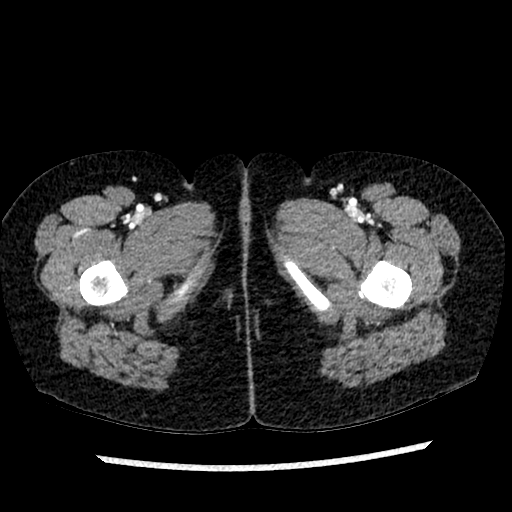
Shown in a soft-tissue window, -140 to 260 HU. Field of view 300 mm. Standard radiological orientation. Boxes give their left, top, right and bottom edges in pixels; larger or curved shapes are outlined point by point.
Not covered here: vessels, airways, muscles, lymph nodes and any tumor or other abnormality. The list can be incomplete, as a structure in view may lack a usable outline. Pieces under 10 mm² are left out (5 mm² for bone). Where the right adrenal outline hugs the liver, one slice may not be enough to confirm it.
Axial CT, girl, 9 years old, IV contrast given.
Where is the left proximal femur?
Outline (379, 261) (391, 264) (403, 270) (411, 280) (411, 290) (408, 297) (397, 307) (381, 305) (370, 300) (365, 295) (362, 297) (359, 294) (362, 284).
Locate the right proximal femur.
Outline (103, 261) (109, 261) (114, 266) (125, 285) (126, 292) (124, 295) (113, 301) (101, 304) (92, 304) (87, 301) (81, 293) (80, 278) (84, 271).
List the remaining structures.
Other bones: left=178, top=284, right=187, bottom=294; outline (287, 261) (293, 262) (314, 287) (327, 299) (329, 302) (327, 308) (320, 310) (310, 301) (288, 271) (285, 265)
Outer skin contour: outline (115, 150) (158, 154) (184, 171) (193, 170) (220, 154) (251, 158) (273, 152) (302, 164) (311, 164) (331, 154) (356, 150) (410, 156) (448, 171) (482, 203) (497, 225) (503, 244) (503, 276) (497, 315) (476, 374) (457, 389) (389, 417) (315, 432) (280, 431) (251, 423) (217, 433) (170, 433) (116, 423) (49, 396) (38, 387) (26, 367) (1, 298) (1, 219) (24, 189) (44, 172) (80, 156)